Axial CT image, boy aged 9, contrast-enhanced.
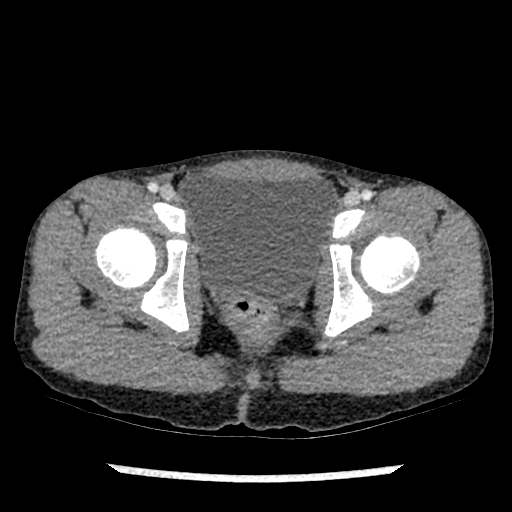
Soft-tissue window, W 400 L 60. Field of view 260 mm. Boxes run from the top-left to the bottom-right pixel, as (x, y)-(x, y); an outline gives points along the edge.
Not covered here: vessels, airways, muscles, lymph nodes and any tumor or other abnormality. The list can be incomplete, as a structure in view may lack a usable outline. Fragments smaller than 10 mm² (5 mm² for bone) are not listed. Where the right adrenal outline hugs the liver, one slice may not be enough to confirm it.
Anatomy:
The urinary bladder is at outline (198, 172) (246, 176) (314, 174) (324, 177) (334, 186) (337, 196) (333, 213) (313, 278) (303, 293) (274, 301) (245, 294) (217, 295) (207, 289) (198, 246) (186, 221) (179, 192) (181, 180); about 41.7 cm² on this slice. Rectum at outline (238, 296) (265, 300) (272, 303) (279, 312) (280, 319) (277, 327) (269, 337) (257, 347) (250, 347) (246, 344) (223, 314) (223, 307) (226, 302); about 5.3 cm² on this slice. Right femoral head at outline (119, 229) (139, 232) (148, 240) (153, 249) (155, 258) (153, 272) (143, 283) (134, 287) (119, 285) (104, 273) (98, 263) (97, 249) (100, 242) (108, 234); about 6.9 cm² on this slice. The left femoral head is at outline (393, 236) (402, 238) (414, 248) (418, 257) (418, 267) (412, 278) (402, 287) (393, 291) (379, 291) (372, 287) (364, 278) (361, 267) (362, 255) (378, 238); about 6.5 cm² on this slice. The other bones are at outline (172, 239) (183, 240) (187, 243) (183, 274) (183, 297) (188, 328) (179, 332) (146, 313) (141, 308) (143, 295) (154, 286) (156, 281) (167, 270) (168, 251) (166, 243); outline (159, 202) (166, 203) (171, 206) (179, 208) (183, 211) (185, 219) (184, 233) (170, 231) (158, 218) (157, 214) (153, 209) (153, 205); outline (333, 244) (348, 245) (350, 247) (351, 274) (370, 300) (372, 311) (368, 317) (334, 336) (329, 336) (325, 333) (325, 330) (333, 301) (333, 269) (330, 255) (330, 246); outline (351, 209) (359, 209) (364, 212) (361, 216) (360, 221) (353, 231) (351, 230) (346, 236) (338, 238) (334, 237) (332, 233) (334, 229) (333, 225) (336, 216) (342, 212). The outer skin contour is at outline (231, 150) (299, 152) (403, 176) (432, 186) (460, 205) (481, 229) (491, 261) (493, 336) (489, 356) (480, 374) (462, 390) (438, 401) (328, 431) (261, 431) (239, 427) (185, 429) (108, 411) (58, 393) (48, 386) (24, 361) (14, 330) (26, 244) (41, 212) (66, 190) (97, 174).